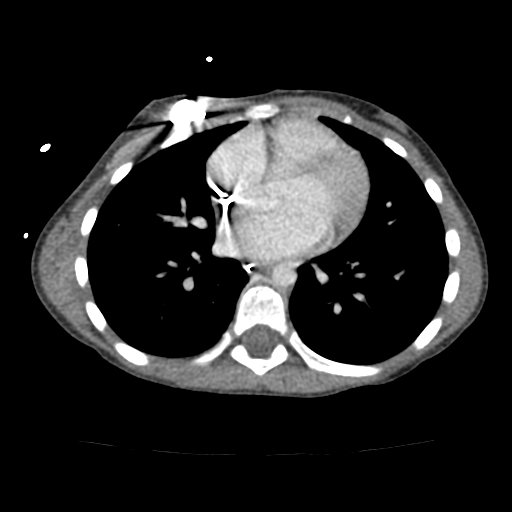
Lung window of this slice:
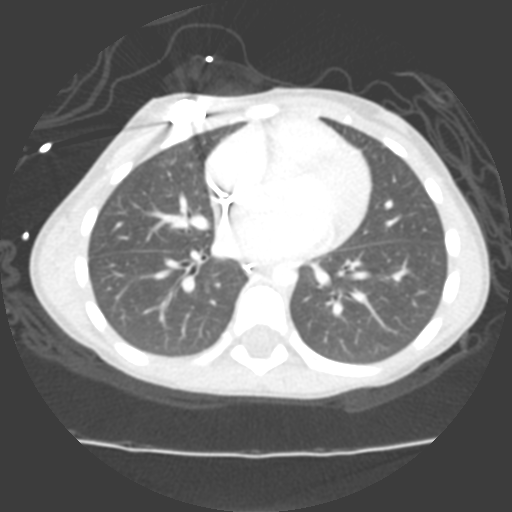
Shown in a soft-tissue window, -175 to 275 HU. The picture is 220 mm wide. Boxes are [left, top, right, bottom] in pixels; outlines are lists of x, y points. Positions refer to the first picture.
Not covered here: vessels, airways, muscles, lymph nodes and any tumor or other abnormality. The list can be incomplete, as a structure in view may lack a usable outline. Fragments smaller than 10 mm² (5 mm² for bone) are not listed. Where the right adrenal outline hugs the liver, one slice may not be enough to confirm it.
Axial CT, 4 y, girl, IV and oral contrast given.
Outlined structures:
| Organ or tissue | Where |
|---|---|
| Vertebral canal | [246, 326, 275, 354] |
| Right lung | outline 232,125 237,128 219,141 203,165 203,178 213,212 213,240 209,253 216,260 234,260 247,280 239,290 231,318 214,343 189,355 160,355 145,351 123,338 98,306 88,271 92,229 108,197 139,164 196,134 with a hole 180,195 186,198 191,214 200,213 210,222 207,230 171,228 168,224 155,227 160,220 152,213 178,213 with a hole 193,249 200,251 205,261 192,272 196,286 188,293 181,287 181,277 191,261 189,253 with a hole 167,259 178,261 180,267 157,280 153,275 168,268 165,265 |
| Left lung | outline 324,116 374,135 405,159 420,177 444,224 449,271 439,308 407,348 379,363 342,363 316,353 301,340 288,316 288,296 297,269 310,258 336,245 352,230 360,218 368,193 363,161 354,149 321,122 320,118 |
| Heart | outline 277,117 318,121 359,154 368,173 367,201 359,222 335,246 302,259 263,261 214,253 216,210 207,182 208,161 226,140 242,128 |
| Esophagus | [244, 261, 270, 272] |
| Bone | [75, 257, 87, 286]; [81, 208, 96, 235]; [86, 302, 105, 330]; [111, 162, 131, 183]; [115, 343, 147, 365]; [162, 129, 185, 147]; outline 226,333 229,334 230,340 215,357 203,363 199,363 196,361 218,347 223,341; outline 239,345 241,345 245,349 247,355 252,359 269,359 278,345 282,345 284,347 287,356 282,362 259,375 249,367 236,360 231,355 232,350; [234, 286, 286, 334]; [248, 105, 276, 118]; outline 293,332 296,334 303,345 327,360 341,364 372,367 378,370 371,375 344,376 312,368 308,365 290,342 290,337; [384, 138, 406, 156]; [415, 318, 441, 348]; [425, 178, 442, 202]; [444, 272, 459, 302]; [446, 229, 460, 255] |
| Body surface (skin) | outline 281,89 336,92 367,101 400,119 428,145 467,205 485,249 487,288 483,303 471,323 441,351 393,379 316,397 221,394 163,385 121,369 68,333 46,309 34,286 31,269 34,247 48,220 130,121 149,104 171,96 237,97 |